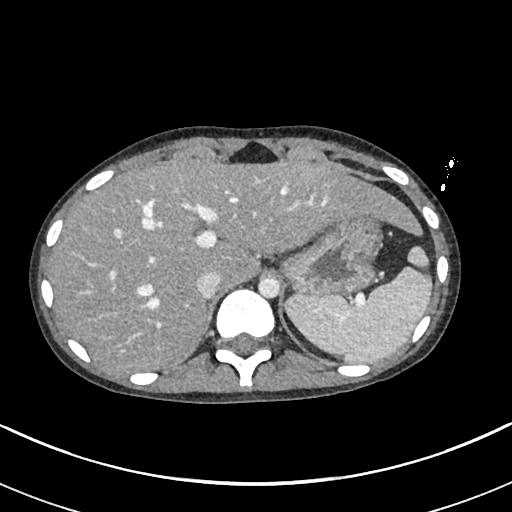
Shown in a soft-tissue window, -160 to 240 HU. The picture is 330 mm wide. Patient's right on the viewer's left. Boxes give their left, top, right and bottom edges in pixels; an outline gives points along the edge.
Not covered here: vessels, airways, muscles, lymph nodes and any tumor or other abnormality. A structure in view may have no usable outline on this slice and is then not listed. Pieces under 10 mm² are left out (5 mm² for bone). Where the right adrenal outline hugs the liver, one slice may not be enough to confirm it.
Axial CT, male, 5 years old, with contrast.
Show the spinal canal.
At left=232, top=333, right=256, bottom=354.
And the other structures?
Liver: outline (278, 162) (330, 168) (383, 190) (409, 209) (421, 228) (421, 234) (416, 235) (372, 216) (342, 218) (290, 249) (255, 251) (253, 253) (260, 263) (258, 269) (231, 282) (223, 284) (217, 272) (204, 273) (197, 280) (197, 289) (206, 302) (199, 336) (181, 357) (160, 368) (128, 370) (108, 365) (66, 331) (56, 310) (51, 258) (70, 211) (83, 197) (124, 174) (151, 166)
Stomach: outline (358, 218) (372, 218) (378, 221) (382, 230) (381, 244) (371, 261) (375, 271) (372, 281) (360, 289) (343, 293) (313, 294) (295, 289) (279, 270) (281, 263) (307, 249) (330, 229)
Spleen: outline (415, 246) (421, 247) (428, 259) (431, 292) (412, 332) (389, 354) (368, 361) (346, 361) (343, 353) (325, 351) (311, 342) (286, 312) (285, 301) (292, 295) (336, 295) (353, 308) (363, 307) (375, 288) (392, 281) (404, 268) (422, 271) (407, 259)
Bones: left=41, top=280, right=52, bottom=306; outline (58, 220) (60, 220) (62, 223) (60, 232) (55, 242) (51, 245) (48, 245) (46, 240) (48, 231) (52, 225); left=68, top=340, right=89, bottom=361; outline (106, 171) (112, 172) (109, 179) (92, 190) (86, 188) (86, 185) (94, 176); left=130, top=373, right=157, bottom=384; outline (220, 349) (230, 351) (244, 360) (252, 356) (256, 352) (265, 349) (270, 352) (270, 356) (266, 360) (263, 360) (258, 363) (253, 369) (251, 374) (251, 385) (240, 385) (240, 373) (238, 370) (231, 363) (220, 361) (216, 357) (216, 353); left=217, top=290, right=273, bottom=337; left=338, top=365, right=369, bottom=376; outline (384, 167) (396, 168) (402, 171) (407, 176) (407, 183) (401, 184) (390, 177) (383, 169); left=412, top=316, right=429, bottom=341; left=423, top=207, right=438, bottom=228; left=437, top=256, right=447, bottom=281
Skin surface: outline (189, 126) (330, 128) (378, 146) (411, 169) (443, 207) (459, 251) (457, 299) (435, 346) (412, 366) (382, 381) (342, 393) (287, 401) (184, 403) (150, 399) (111, 391) (66, 366) (46, 341) (30, 295) (32, 249) (46, 216) (77, 181) (110, 156) (154, 134)